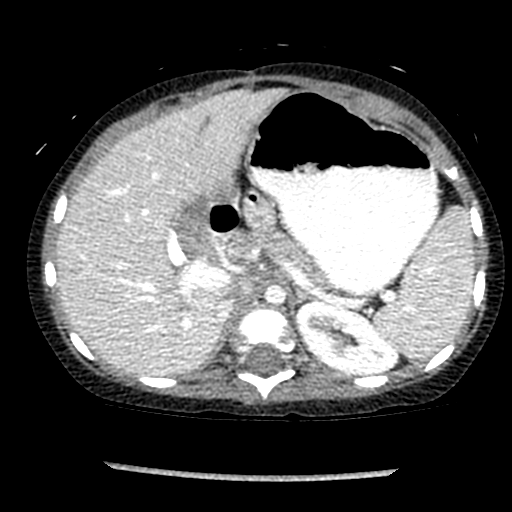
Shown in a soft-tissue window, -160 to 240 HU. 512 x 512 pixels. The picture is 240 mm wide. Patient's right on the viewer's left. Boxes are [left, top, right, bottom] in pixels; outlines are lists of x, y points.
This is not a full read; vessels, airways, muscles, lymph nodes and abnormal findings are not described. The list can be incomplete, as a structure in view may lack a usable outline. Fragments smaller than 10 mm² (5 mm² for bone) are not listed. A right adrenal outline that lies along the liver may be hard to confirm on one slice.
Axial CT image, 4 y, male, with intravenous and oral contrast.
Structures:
- Vertebral canal: outline 258,347 274,348 277,351 282,362 283,365 281,369 269,376 264,376 253,372 249,368 249,360 253,351
- Liver: outline 273,88 282,88 285,92 248,128 226,184 206,189 188,199 173,214 165,230 165,256 177,275 194,288 216,287 227,295 221,331 214,344 199,364 170,373 139,374 105,361 70,323 57,270 60,232 82,183 118,141 146,124 226,92
- Spleen: outline 452,205 465,208 471,231 473,271 467,310 460,326 441,349 426,358 410,359 376,328 373,319 378,311 398,299 406,270 441,215
- Stomach: outline 300,90 328,96 407,134 431,160 437,181 435,216 400,272 371,296 353,295 338,289 286,228 275,199 260,189 252,177 249,146 255,123 283,97
- Pancreas: outline 236,232 244,232 257,236 267,236 277,233 287,238 307,256 327,286 319,284 305,271 294,257 274,249 262,247 259,251 258,258 253,262 245,261 237,256 229,256 227,254 227,244
- Duodenum: outline 218,203 230,203 237,208 239,215 239,223 233,230 225,233 218,233 211,229 208,220 209,210 212,205
- Small bowel: outline 224,188 230,188 234,198 232,200 212,201 205,211 205,226 213,240 219,265 200,257 192,257 187,261 181,272 177,272 170,261 167,250 167,231 170,222 194,197; outline 246,187 253,188 262,192 272,202 277,213 277,224 272,232 262,232 248,227 245,213 242,207 242,194 244,188
- Left adrenal: [295, 286, 308, 300]
- Left kidney: outline 312,302 354,313 365,319 392,348 396,357 394,364 381,373 355,374 330,365 313,355 302,341 296,325 298,309
- Bone: [45, 262, 56, 285]; [54, 195, 66, 222]; [70, 333, 93, 359]; [140, 375, 175, 387]; outline 289,369 293,370 294,373 289,378 282,380 273,386 265,397 253,384 241,379 238,375 243,373 250,373 265,379 281,371; outline 258,309 276,311 286,320 286,324 283,327 284,335 281,335 278,338 278,341 283,344 288,344 291,340 293,342 293,346 289,351 283,351 274,344 266,341 257,343 249,343 245,341 248,338 241,333 239,329 240,324 245,316; [355, 375, 386, 387]; [426, 345, 453, 370]; [445, 167, 457, 179]; [469, 207, 482, 236]; [472, 271, 484, 305]
- Body surface (skin): outline 283,61 344,65 388,80 421,101 457,142 492,204 506,260 501,303 483,346 460,379 441,396 418,405 356,417 254,420 221,413 175,415 115,403 91,393 71,376 52,350 38,325 29,298 26,275 28,240 34,215 48,185 87,130 113,106 142,88 191,72 251,68